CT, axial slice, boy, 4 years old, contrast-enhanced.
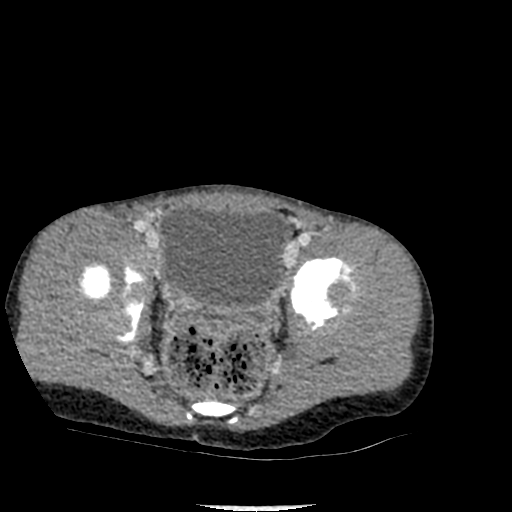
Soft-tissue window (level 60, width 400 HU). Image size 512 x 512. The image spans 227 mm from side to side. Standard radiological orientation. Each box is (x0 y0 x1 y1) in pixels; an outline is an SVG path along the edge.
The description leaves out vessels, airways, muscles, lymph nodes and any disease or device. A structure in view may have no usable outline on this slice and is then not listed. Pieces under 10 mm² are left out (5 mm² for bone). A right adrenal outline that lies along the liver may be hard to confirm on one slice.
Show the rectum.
Outline M235 313L255 316L264 328L270 347V364L261 390L246 399L185 396L175 392L165 377L161 359L164 336L171 322L182 315L218 318Z.
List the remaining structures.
- Right femoral head: (79 263 110 299)
- Urinary bladder: outline M175 205L266 208L281 214L290 231L283 250L282 283L277 294L267 303L247 309L217 308L171 296L162 280L158 220L166 209Z
- Other bones: (121 302 142 341); (125 269 141 283); (194 402 233 415); outline M327 258L340 260L347 266L349 272L346 279H337L327 288V299L336 310V313L326 319L321 325L315 327L294 309L292 305V289L294 278L305 263L314 259Z
- Outer skin contour: outline M202 184L260 188L356 216L384 229L409 251L429 291L433 347L425 382L408 406L391 415L349 422L304 445L265 451H234L125 433L70 420L52 408L24 363L5 308L10 280L28 243L53 220L78 208Z